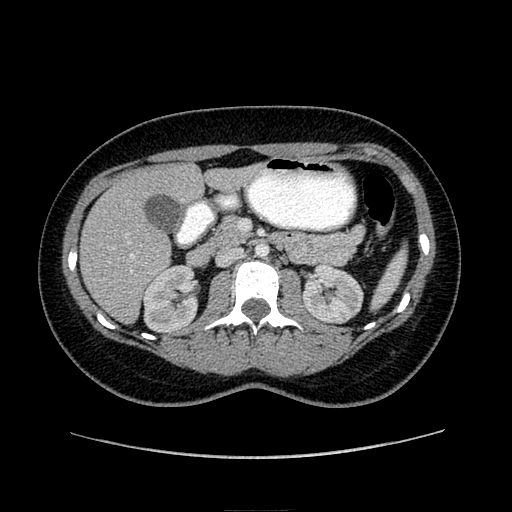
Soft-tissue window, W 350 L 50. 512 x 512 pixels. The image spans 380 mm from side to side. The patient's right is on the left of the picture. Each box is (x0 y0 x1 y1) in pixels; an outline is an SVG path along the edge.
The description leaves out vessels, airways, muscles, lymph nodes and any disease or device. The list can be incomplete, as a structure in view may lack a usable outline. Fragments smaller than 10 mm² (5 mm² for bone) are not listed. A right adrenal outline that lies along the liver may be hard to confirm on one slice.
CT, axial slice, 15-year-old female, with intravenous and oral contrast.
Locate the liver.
Outline M262 161L254 176L238 188L222 191L205 183L203 194L190 201L181 202L169 193H157L143 201V217L155 230L169 237L171 262L147 280L135 324L128 325L115 319L89 294L79 264L80 237L92 207L113 182L138 168L163 163H194L203 175L209 169H240Z; about 66.0 cm² on this slice.
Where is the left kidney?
Outline M321 265L346 272L357 281L362 290L363 298L358 311L340 323H326L319 320L306 308L303 302V291L306 282L315 275L316 267Z; about 14.7 cm² on this slice.
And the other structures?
Gallbladder: (143 196 181 232); about 5.8 cm² on this slice
Right kidney: outline M177 265L188 266L193 270L191 280L197 300V310L186 326L165 332L156 331L150 328L144 319V293L149 283L157 275Z; about 16.0 cm² on this slice
Stomach: outline M273 158L342 165L355 184L353 217L336 229L302 231L270 224L243 204L235 210L224 211L193 246L183 248L176 243L175 232L189 205L208 200L216 194L244 189Z; about 47.9 cm² on this slice
Duodenum: outline M226 229L237 230L242 232L246 235V237L240 243L229 245L214 252L209 257L206 264L202 267H196L188 261V255L192 251L202 245L215 233Z; (274 233 308 263); about 9.8 cm² on this slice
Small intestine: (310 223 364 265); about 8.6 cm² on this slice
Large intestine: (360 170 397 241); about 10.3 cm² on this slice
Spleen: outline M403 243L405 245V261L401 276L397 284L383 303L375 310H372L371 303L375 289L389 265L398 255L401 245Z; about 5.1 cm² on this slice
Skeleton: (68 252 76 269); (98 314 114 328); (142 333 154 339); outline M256 261L267 264L277 273V309L284 317L292 319L297 324L273 326L267 321L261 323L260 321L270 312L271 308L262 297L252 296L245 300L240 307L241 312L250 322L243 321L238 324L220 323L207 328V326L216 320L227 316L233 309L235 305V280L238 268L246 262Z; (365 322 374 328); (397 294 409 311); (419 234 429 253)
Outer skin contour: outline M229 106H319L367 116L388 126L410 143L439 180L449 200L459 236L461 270L457 296L447 325L429 357L408 381L391 394L363 405L324 407L265 389H243L194 405H145L119 397L97 384L74 364L55 338L40 297L38 255L48 212L68 177L95 149L137 124L177 112Z